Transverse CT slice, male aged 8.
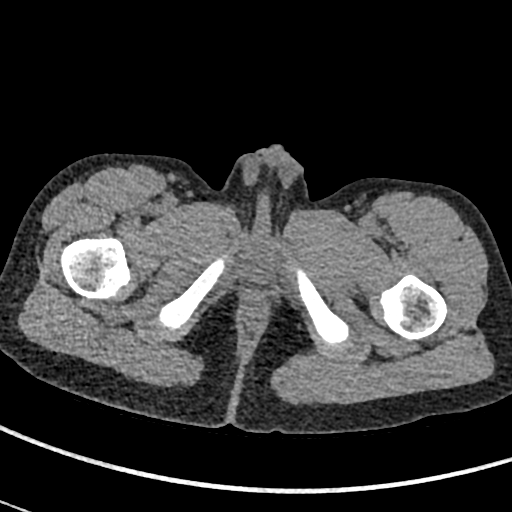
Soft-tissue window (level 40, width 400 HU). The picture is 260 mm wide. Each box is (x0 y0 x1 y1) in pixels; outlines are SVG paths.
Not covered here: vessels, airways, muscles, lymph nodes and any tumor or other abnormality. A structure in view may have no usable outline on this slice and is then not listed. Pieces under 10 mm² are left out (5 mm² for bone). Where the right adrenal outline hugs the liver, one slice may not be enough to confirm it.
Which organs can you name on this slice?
Right proximal femur and left proximal femur.
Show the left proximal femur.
Outline M406 274L417 276L438 292L446 304V314L442 324L433 333L414 341L397 334L388 326L383 317L384 307L380 300L381 294L395 285Z.
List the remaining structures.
Right proximal femur: outline M105 237H114L121 242L130 271V281L120 289L115 297L90 299L76 293L67 282L61 268V253L68 244L75 240Z
Other bones: outline M219 259L222 260L223 263L221 272L189 317L178 327L173 328L165 325L160 320L162 308L182 295L209 266Z; outline M299 270L312 284L328 309L347 326V336L345 339L339 342L330 343L319 334L301 296L298 282Z
Skin surface: outline M267 146L287 151L301 167L310 189L319 195L357 180L393 178L445 186L473 203L488 224L510 269V397L470 411L371 431L324 435L253 433L228 427L171 423L109 407L49 385L1 355V263L33 199L62 169L97 154H146L180 160L206 180L218 182L241 157Z